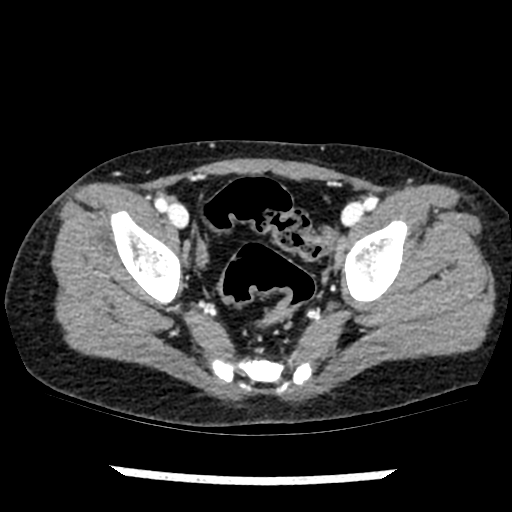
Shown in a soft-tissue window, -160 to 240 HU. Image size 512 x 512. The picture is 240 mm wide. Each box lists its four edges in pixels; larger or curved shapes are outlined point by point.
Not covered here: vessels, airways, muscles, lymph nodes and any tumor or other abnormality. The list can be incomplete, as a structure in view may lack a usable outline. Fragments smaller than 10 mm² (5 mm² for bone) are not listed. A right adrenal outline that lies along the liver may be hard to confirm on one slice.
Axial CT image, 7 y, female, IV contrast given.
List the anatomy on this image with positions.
[{"structure": "large intestine", "location": ["outline (241, 175) (267, 175) (281, 182) (292, 195) (295, 205) (307, 211) (320, 234) (323, 226) (331, 226) (335, 230) (335, 244) (331, 251) (313, 261) (305, 261) (278, 246) (271, 229) (265, 233) (255, 233) (249, 223) (238, 220) (228, 233) (218, 233) (207, 227) (200, 218) (201, 205) (227, 181)", "outline (254, 240) (272, 246) (317, 280) (315, 297) (289, 318) (278, 323) (261, 325) (256, 320) (281, 300) (284, 295) (281, 291) (262, 295) (240, 309) (228, 307) (217, 294) (220, 275) (236, 248) (245, 241)"]},
{"structure": "skeleton", "location": ["outline (119, 211) (125, 211) (136, 225) (166, 246) (178, 259) (179, 284) (175, 295) (168, 302) (161, 302) (151, 296) (134, 279) (121, 260) (111, 225) (112, 214)", "left=213, top=360, right=233, bottom=381", "outline (254, 360) (266, 360) (272, 363) (277, 363) (282, 366) (278, 378) (273, 381) (253, 379) (239, 366) (240, 363) (245, 363) (248, 361) (251, 362)", "left=278, top=383, right=287, bottom=391", "left=293, top=363, right=310, bottom=384", "outline (393, 221) (402, 221) (407, 227) (400, 268) (390, 285) (377, 298) (369, 301) (357, 300) (347, 287) (344, 269) (346, 256) (357, 241)"]},
{"structure": "outer skin contour", "location": ["outline (207, 140) (343, 143) (382, 148) (467, 176) (486, 188) (510, 215) (510, 301) (491, 353) (478, 377) (455, 391) (388, 411) (314, 423) (249, 427) (195, 427) (135, 417) (70, 397) (35, 377) (20, 353) (3, 300) (16, 254) (34, 221) (71, 184) (112, 158) (149, 147)"]}]